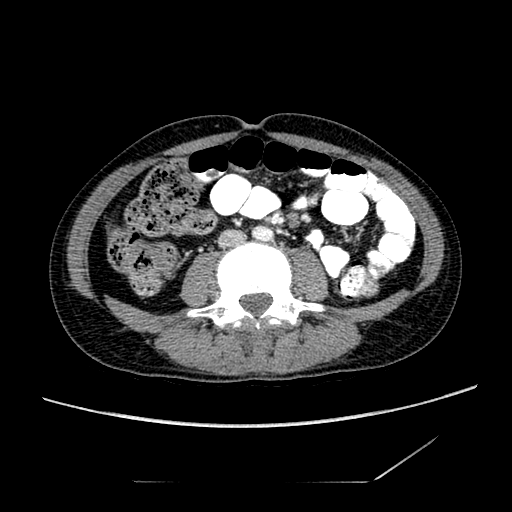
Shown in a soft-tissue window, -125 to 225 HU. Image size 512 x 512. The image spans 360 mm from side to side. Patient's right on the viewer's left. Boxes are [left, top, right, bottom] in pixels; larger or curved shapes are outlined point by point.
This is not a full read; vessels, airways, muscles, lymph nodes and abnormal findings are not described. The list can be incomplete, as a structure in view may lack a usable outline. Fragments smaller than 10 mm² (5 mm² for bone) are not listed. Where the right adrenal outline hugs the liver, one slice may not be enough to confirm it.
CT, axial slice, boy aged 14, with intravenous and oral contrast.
Outlined structures:
- Large bowel: outline 170,157 180,158 200,183 202,190 196,206 212,211 216,225 207,233 166,235 177,249 177,267 161,290 143,298 129,287 126,277 110,265 108,230 122,220 125,207 137,199 146,174; outline 356,256 362,257 367,262 368,272 379,281 380,287 378,292 370,299 362,299 359,301 343,300 339,298 335,292 335,284 342,274 348,261; area 49.8 cm²
- Small bowel: outline 246,134 264,142 275,140 345,158 373,172 399,195 413,216 414,241 409,255 383,276 374,277 369,269 369,257 378,247 385,230 384,223 376,214 375,203 371,200 364,216 351,224 330,221 323,215 319,203 307,209 287,209 298,196 316,193 319,202 323,196 322,180 296,169 269,172 253,168 247,171 246,178 250,182 268,188 281,202 267,215 259,219 237,212 220,215 210,203 212,184 201,183 193,175 188,168 187,157 203,148 233,143; outline 315,228 319,229 322,232 325,239 330,244 339,246 348,252 347,259 340,273 335,278 329,276 320,256 306,241 306,237 309,232; area 68.6 cm²
- Bone: outline 247,243 258,243 279,250 289,266 291,280 288,288 291,295 302,302 319,304 322,309 302,309 294,323 286,319 270,323 273,317 271,315 261,316 271,305 272,296 268,292 253,292 245,293 238,300 242,308 252,316 240,318 239,325 235,326 233,322 218,325 213,319 189,315 190,310 205,308 216,302 222,291 217,276 221,260 237,246
- Body surface (skin): outline 288,112 325,118 363,134 419,176 444,205 459,240 461,280 453,309 435,338 414,355 384,367 284,381 204,383 146,377 106,367 86,355 68,335 58,317 48,272 54,234 80,189 127,147 172,122 221,114 255,123